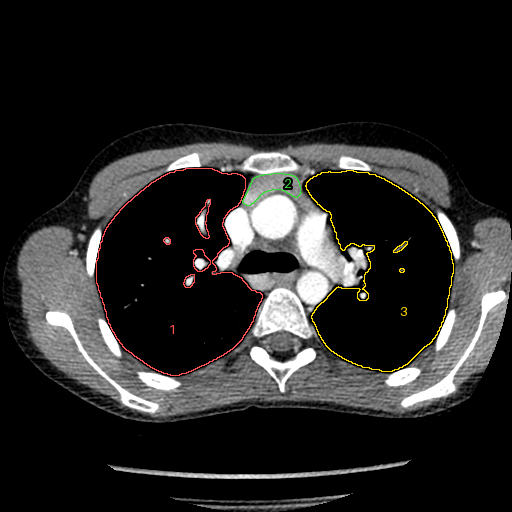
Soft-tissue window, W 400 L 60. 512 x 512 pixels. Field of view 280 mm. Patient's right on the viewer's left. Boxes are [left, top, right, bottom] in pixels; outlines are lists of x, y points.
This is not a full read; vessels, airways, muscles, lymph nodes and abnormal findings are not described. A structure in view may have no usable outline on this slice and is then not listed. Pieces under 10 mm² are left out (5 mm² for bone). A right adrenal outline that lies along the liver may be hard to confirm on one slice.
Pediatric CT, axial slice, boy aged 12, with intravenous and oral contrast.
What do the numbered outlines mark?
1: right lung
2: thymus
3: left lung
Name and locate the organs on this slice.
Vertebral canal: outline 280,331 286,332 290,335 292,339 292,345 290,349 287,351 277,351 273,349 270,345 270,338 272,335
Right lung: outline 185,168 212,168 245,178 240,202 223,219 229,243 212,261 216,267 212,273 232,272 252,290 260,292 262,298 249,328 232,349 191,371 170,375 144,363 116,338 96,283 96,260 104,231 119,210 151,182 with a hole 208,199 205,224 209,236 206,238 200,233 195,218 with a hole 196,249 201,249 210,261 201,271 193,265 196,256 193,251 with a hole 191,274 194,281 186,287 184,280; area 70.9 cm²
Left lung: outline 346,170 375,174 417,199 437,220 451,252 453,273 441,326 429,344 407,364 392,371 362,367 337,355 325,345 311,318 316,307 338,286 359,288 357,297 360,300 368,297 362,289 364,274 370,267 366,253 374,246 351,243 342,250 330,213 317,204 305,186 310,178 321,172; area 59.0 cm²
Thymus: outline 271,173 284,173 295,176 299,182 301,192 300,194 297,197 294,197 283,190 273,189 261,194 250,205 244,204 242,200 252,179 259,175; area 3.3 cm²
Esophagus: [273, 271, 297, 281]
Bone: outline 49,311 59,311 67,314 71,320 74,331 81,346 92,361 111,380 123,389 139,398 157,404 157,409 152,412 126,405 122,401 121,394 118,390 99,373 84,357 70,332 63,326 55,326 48,322 46,319 46,314; outline 97,230 99,230 100,232 100,238 97,246 93,272 90,275 87,271 86,257 90,240; outline 101,319 106,323 117,343 120,352 118,356 108,347 103,338 99,326 99,320; outline 139,372 155,373 165,376 178,382 179,384 176,387 168,390 158,389 144,382 140,378; [168, 153, 200, 169]; outline 282,151 285,152 295,162 298,167 296,170 284,170 280,173 258,173 253,170 245,171 242,168 243,164 253,155; outline 254,347 259,347 263,349 271,360 280,363 286,363 294,360 300,352 308,348 311,348 313,350 315,356 311,361 300,366 290,374 284,382 283,391 281,391 276,379 266,369 257,363 250,355 250,352; outline 278,288 289,290 299,300 307,323 307,327 305,327 301,332 305,337 282,327 275,331 271,331 263,337 256,337 252,333 252,328 259,318 266,300 271,292; [340, 157, 369, 169]; outline 406,368 416,368 419,370 419,373 414,379 401,385 389,385 386,382 392,374; outline 500,290 505,294 505,297 487,312 480,334 473,348 453,376 452,383 454,389 445,395 417,401 407,406 402,405 402,401 405,398 435,385 454,368 471,343 478,329 482,312 481,300 483,296 487,293; outline 452,310 455,316 451,330 445,343 439,349 437,349 436,343 438,336 448,314; outline 439,214 443,214 447,218 455,231 459,247 458,257 454,255 448,238 440,222 438,216
Body surface (skin): outline 350,121 390,124 430,141 450,160 476,197 510,218 510,301 489,360 471,393 459,406 440,415 418,419 387,419 315,409 253,408 172,423 147,423 117,417 85,402 43,374 21,350 1,298 1,267 24,229 66,196 91,160 107,145 136,130 168,123 275,133